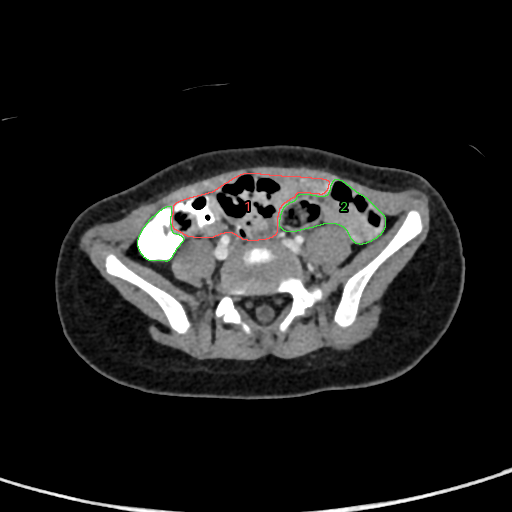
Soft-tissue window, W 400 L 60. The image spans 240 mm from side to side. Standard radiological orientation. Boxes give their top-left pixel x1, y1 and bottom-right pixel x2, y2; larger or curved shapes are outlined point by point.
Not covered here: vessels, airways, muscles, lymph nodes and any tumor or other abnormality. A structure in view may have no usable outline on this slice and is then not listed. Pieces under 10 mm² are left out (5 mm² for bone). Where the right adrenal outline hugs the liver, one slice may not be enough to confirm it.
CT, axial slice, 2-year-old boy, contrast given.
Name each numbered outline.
1: small bowel
2: large bowel
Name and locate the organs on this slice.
- Large bowel: x1=137 y1=206 x2=184 y2=261; outline [334, 179, 342, 180, 366, 197, 384, 215, 385, 227, 380, 235, 371, 241, 359, 244, 350, 238, 342, 226, 335, 223, 324, 223, 296, 231, 285, 231, 279, 226, 280, 214, 286, 204, 293, 201, 299, 194, 326, 195]; area 12.3 cm²
- Small bowel: outline [243, 173, 322, 178, 329, 184, 322, 194, 298, 192, 285, 202, 279, 209, 276, 234, 266, 239, 247, 240, 231, 232, 213, 237, 193, 237, 173, 228, 173, 205, 176, 202, 211, 192]; area 14.3 cm²
- Bone: outline [111, 254, 129, 270, 148, 283, 170, 295, 180, 304, 189, 324, 183, 333, 178, 332, 172, 327, 162, 307, 145, 290, 138, 285, 113, 275, 107, 271, 106, 259]; x1=216 y1=297 x2=240 y2=323; x1=247 y1=249 x2=270 y2=262; outline [291, 278, 298, 279, 303, 287, 310, 293, 319, 290, 321, 292, 321, 296, 318, 299, 316, 299, 310, 306, 306, 307, 302, 314, 294, 316, 285, 329, 282, 330, 280, 328, 280, 325, 289, 314, 292, 308, 293, 296, 288, 291, 280, 291, 278, 288, 283, 281]; outline [411, 211, 415, 211, 419, 214, 421, 230, 389, 255, 375, 269, 361, 292, 353, 321, 349, 325, 341, 326, 335, 320, 335, 315, 342, 300, 344, 288, 348, 280, 382, 252, 398, 232]
- Body surface (skin): outline [272, 144, 309, 146, 369, 164, 405, 170, 426, 180, 439, 193, 457, 226, 465, 262, 461, 298, 441, 339, 414, 367, 390, 381, 357, 389, 281, 399, 160, 395, 127, 387, 93, 369, 66, 338, 56, 305, 56, 263, 72, 223, 93, 204, 185, 158, 212, 150]